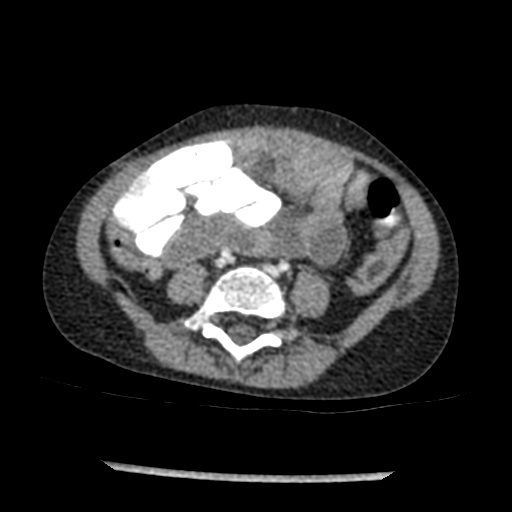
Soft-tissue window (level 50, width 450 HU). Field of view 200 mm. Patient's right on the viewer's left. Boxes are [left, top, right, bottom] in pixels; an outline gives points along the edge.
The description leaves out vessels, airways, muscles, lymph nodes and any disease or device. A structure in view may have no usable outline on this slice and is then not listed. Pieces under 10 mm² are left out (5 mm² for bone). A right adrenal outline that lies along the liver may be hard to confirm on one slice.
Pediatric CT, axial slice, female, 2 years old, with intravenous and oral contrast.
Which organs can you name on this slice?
Small intestine and large intestine.
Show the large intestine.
Outline 109,218 114,220 124,230 132,234 133,244 141,254 152,258 161,264 162,273 161,277 157,281 148,279 138,271 129,270 123,267 110,255 105,240 105,227; [344, 168, 371, 212]; outline 405,229 408,229 410,232 409,243 402,258 388,277 374,291 368,294 355,295 352,293 346,281 355,271 364,256 371,251 375,244 390,239.
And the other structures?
Small intestine: outline 237,133 294,136 317,142 346,156 352,165 343,185 340,209 347,215 356,214 363,208 368,187 374,178 383,176 389,179 399,194 405,216 404,226 392,235 378,237 366,217 347,220 344,224 347,245 339,259 330,265 319,265 303,256 245,255 221,245 186,265 168,268 156,255 143,250 137,243 136,233 118,221 113,214 115,204 133,180 161,156 196,140
Bones: outline 238,268 255,268 272,279 280,292 284,305 283,311 274,317 264,317 254,313 246,314 235,309 214,311 208,314 196,329 185,325 185,322 202,307 217,282 228,272; outline 206,324 211,324 220,328 238,346 246,345 262,334 271,334 276,330 286,331 289,334 289,337 283,340 277,346 268,344 264,345 250,353 245,354 240,359 237,359 229,350 223,346 217,338 206,337 203,334 203,327
Skin surface: outline 238,102 309,106 333,112 358,124 382,142 427,187 441,207 457,250 459,283 455,315 439,356 406,387 387,395 355,401 282,401 248,397 125,369 76,347 56,327 44,297 42,270 54,227 72,197 99,170 155,134 201,110